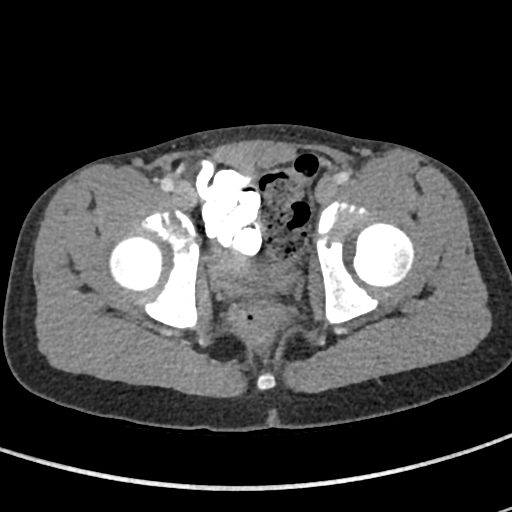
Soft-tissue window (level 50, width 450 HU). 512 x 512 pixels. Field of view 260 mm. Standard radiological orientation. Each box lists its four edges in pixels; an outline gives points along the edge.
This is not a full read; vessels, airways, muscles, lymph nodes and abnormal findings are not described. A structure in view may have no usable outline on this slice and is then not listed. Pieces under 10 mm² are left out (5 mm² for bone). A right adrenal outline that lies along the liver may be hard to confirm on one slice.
Axial CT, boy aged 8, contrast given.
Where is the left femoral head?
Outline (374, 223) (387, 223) (395, 226) (408, 236) (413, 246) (413, 260) (408, 274) (401, 282) (392, 286) (375, 287) (365, 283) (359, 278) (353, 265) (356, 239) (367, 226); 8.2 cm².
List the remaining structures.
Right femoral head: left=110, top=236, right=161, bottom=291; 6.0 cm²
Small intestine: outline (203, 159) (213, 162) (218, 169) (235, 169) (254, 180) (259, 193) (255, 222) (261, 241) (251, 260) (253, 273) (208, 271) (211, 248) (202, 219) (200, 195) (195, 185) (198, 163); 14.5 cm²
Urinary bladder: left=210, top=273, right=276, bottom=299; 3.7 cm²
Rectum: left=226, top=301, right=298, bottom=354; 6.4 cm²
Large intestine: outline (306, 151) (319, 157) (319, 169) (311, 183) (314, 197) (309, 227) (311, 255) (294, 290) (285, 294) (270, 277) (256, 271) (253, 266) (263, 241) (257, 222) (261, 195) (256, 180) (266, 170) (290, 166) (297, 154); 16.8 cm²
Other bones: outline (178, 212) (190, 221) (194, 231) (192, 239) (198, 248) (194, 287) (196, 320) (189, 327) (169, 325) (155, 319) (146, 310) (147, 304) (153, 302) (160, 294) (166, 293) (171, 287) (169, 276) (174, 266) (174, 250) (166, 239) (145, 227) (143, 223) (153, 214) (166, 214) (164, 227) (176, 236) (187, 237) (189, 233) (178, 217); left=259, top=376, right=272, bottom=387; outline (333, 203) (344, 204) (345, 207) (337, 211) (336, 218) (333, 224) (325, 234) (322, 234) (318, 228) (320, 217) (323, 211); outline (322, 238) (325, 238) (328, 246) (334, 242) (338, 242) (341, 245) (343, 266) (353, 281) (376, 301) (376, 305) (372, 309) (337, 323) (328, 319) (326, 315) (324, 279) (318, 256) (318, 242)
Skin surface: outline (253, 124) (302, 125) (400, 144) (422, 152) (455, 171) (479, 200) (503, 253) (510, 261) (510, 368) (462, 393) (386, 417) (319, 429) (270, 429) (241, 435) (157, 429) (97, 417) (57, 405) (26, 389) (1, 354) (1, 301) (18, 234) (36, 200) (64, 176) (100, 158) (196, 132)